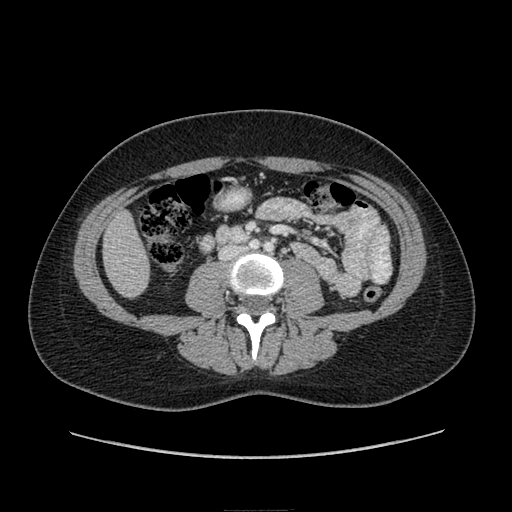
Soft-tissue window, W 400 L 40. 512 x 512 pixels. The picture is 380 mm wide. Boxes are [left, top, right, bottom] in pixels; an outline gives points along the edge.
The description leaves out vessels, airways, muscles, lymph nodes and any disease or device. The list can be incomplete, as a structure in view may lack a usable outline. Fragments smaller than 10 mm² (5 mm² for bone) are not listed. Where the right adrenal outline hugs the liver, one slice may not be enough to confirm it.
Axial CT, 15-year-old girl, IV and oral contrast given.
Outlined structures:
| Label | Position |
|---|---|
| Liver | outline 123,209 127,209 131,213 150,268 145,289 131,298 117,291 102,260 105,229 115,215 |
| Stomach | [213, 185, 252, 212] |
| Duodenum | [201, 225, 247, 255] |
| Small bowel | outline 275,197 298,200 321,216 341,214 360,199 370,203 388,232 392,263 389,281 382,283 365,279 356,296 341,296 313,266 296,256 289,243 306,243 321,255 339,263 344,250 342,234 329,225 317,224 307,218 259,220 255,213 258,207 |
| Large bowel | outline 202,173 210,178 210,196 204,212 190,219 190,225 184,235 186,259 181,265 164,267 154,258 152,245 140,227 138,205 153,186; [300, 174, 358, 213]; [363, 285, 383, 303] |
| Bone | outline 249,254 262,254 272,258 277,262 281,268 283,278 281,284 275,290 265,294 250,293 248,291 250,288 268,290 273,284 273,276 263,264 259,264 252,259 239,265 237,264 242,257; outline 267,312 272,314 275,319 272,323 268,324 262,330 259,338 257,354 255,357 253,357 252,341 250,334 247,328 238,322 237,318 241,314 247,314 254,323 257,323 260,317 |
| Body surface (skin) | outline 232,110 289,110 341,122 385,145 422,182 459,242 473,286 475,316 471,338 463,356 449,372 427,387 380,407 329,407 274,395 248,395 198,409 145,411 78,391 48,370 30,335 30,288 46,239 78,185 105,154 138,132 178,118 |